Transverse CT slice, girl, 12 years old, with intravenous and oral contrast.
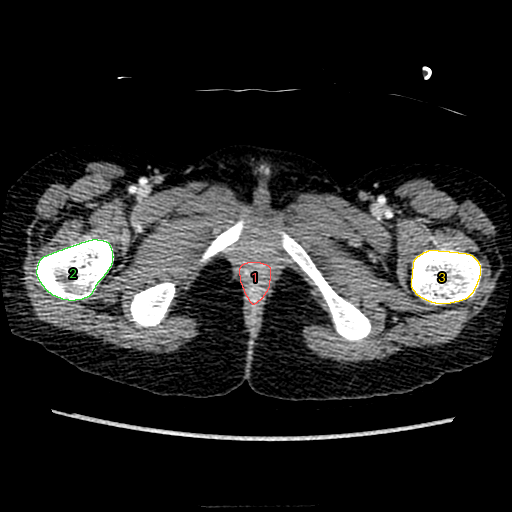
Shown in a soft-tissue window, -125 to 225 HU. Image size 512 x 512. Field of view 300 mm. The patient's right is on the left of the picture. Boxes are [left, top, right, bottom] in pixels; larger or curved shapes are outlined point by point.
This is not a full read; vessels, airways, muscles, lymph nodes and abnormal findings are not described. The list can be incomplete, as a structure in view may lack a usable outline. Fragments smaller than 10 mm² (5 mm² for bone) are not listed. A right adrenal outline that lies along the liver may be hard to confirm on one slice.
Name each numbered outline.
1: rectum
2: upper right femur
3: upper left femur
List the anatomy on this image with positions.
- Rectum: [239, 262, 270, 304]
- Upper right femur: outline 92,239 108,242 113,256 111,266 92,293 82,299 68,300 48,292 36,274 39,260 58,250
- Upper left femur: outline 428,250 466,253 478,261 480,265 479,279 473,292 467,298 450,303 435,303 415,293 411,287 413,261
- Remaining bones: [130, 283, 174, 326]; outline 238,223 241,223 241,228 238,237 235,241 226,247 229,249 225,248 210,256 205,257 204,256 206,252 217,237; outline 284,236 289,237 298,244 336,294 350,303 367,319 370,328 365,336 357,340 351,340 337,331 331,310 324,295 316,283 285,249 283,246
- Body surface (skin): outline 84,144 126,146 182,163 193,162 227,146 261,146 310,158 332,176 344,181 383,166 404,162 446,164 474,172 500,192 510,211 510,299 495,344 480,363 411,393 349,401 274,399 246,387 217,397 170,397 81,371 21,337 12,328 1,299 0,240 1,211 14,183 45,156